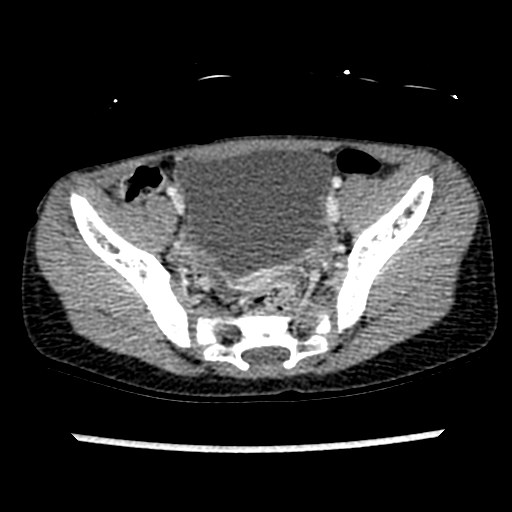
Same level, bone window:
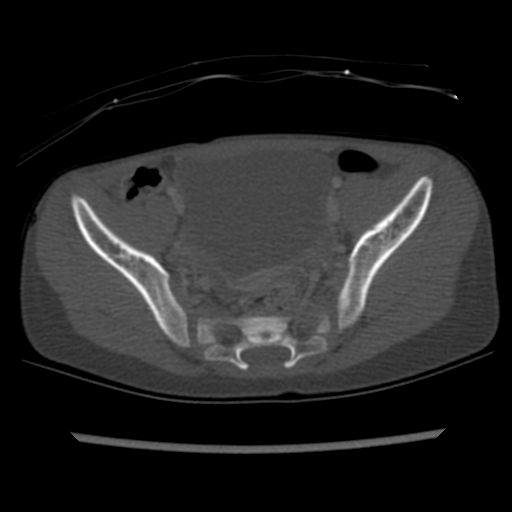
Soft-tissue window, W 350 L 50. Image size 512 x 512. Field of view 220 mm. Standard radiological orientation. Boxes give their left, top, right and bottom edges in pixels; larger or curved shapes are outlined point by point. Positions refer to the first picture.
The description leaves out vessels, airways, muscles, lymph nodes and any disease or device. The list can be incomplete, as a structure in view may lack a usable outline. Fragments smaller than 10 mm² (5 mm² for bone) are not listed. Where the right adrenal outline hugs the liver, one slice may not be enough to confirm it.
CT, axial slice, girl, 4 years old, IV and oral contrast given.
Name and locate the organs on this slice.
[{"structure": "large intestine", "location": ["left=111, top=161, right=166, bottom=204", "left=240, top=269, right=306, bottom=315", "left=336, top=147, right=383, bottom=175"]},
{"structure": "urinary bladder", "location": ["outline (259, 150) (312, 150) (328, 158) (331, 173) (325, 215) (329, 234) (307, 251) (235, 276) (187, 234) (184, 224) (186, 203) (174, 182) (174, 170) (186, 160) (225, 159)"]},
{"structure": "bones", "location": ["outline (73, 194) (85, 198) (109, 228) (136, 248) (151, 254) (169, 274) (170, 289) (185, 312) (189, 346) (181, 346) (172, 341) (159, 327) (135, 288) (86, 243) (73, 215) (70, 203)", "outline (246, 316) (288, 317) (285, 330) (288, 335) (295, 340) (304, 340) (318, 335) (325, 339) (327, 348) (324, 351) (302, 357) (290, 368) (283, 365) (290, 358) (290, 350) (285, 346) (274, 344) (244, 349) (240, 353) (240, 357) (248, 365) (245, 370) (226, 360) (206, 359) (204, 351) (212, 344) (198, 342) (196, 335) (198, 320) (200, 318) (218, 320) (211, 330) (215, 342) (221, 346) (233, 347) (245, 336) (237, 324) (229, 322)", "left=316, top=315, right=329, bottom=333", "outline (425, 175) (432, 181) (432, 193) (425, 215) (413, 233) (375, 274) (360, 315) (353, 323) (339, 330) (337, 299) (356, 240) (364, 230) (386, 214) (419, 177)"]},
{"structure": "skin surface", "location": ["outline (254, 134) (313, 134) (355, 143) (420, 144) (441, 150) (457, 160) (475, 182) (489, 219) (498, 301) (497, 322) (489, 340) (469, 355) (378, 385) (326, 393) (239, 398) (153, 392) (87, 373) (43, 355) (26, 332) (20, 286) (26, 238) (47, 190) (65, 174) (93, 164) (139, 157) (177, 145)"]}]